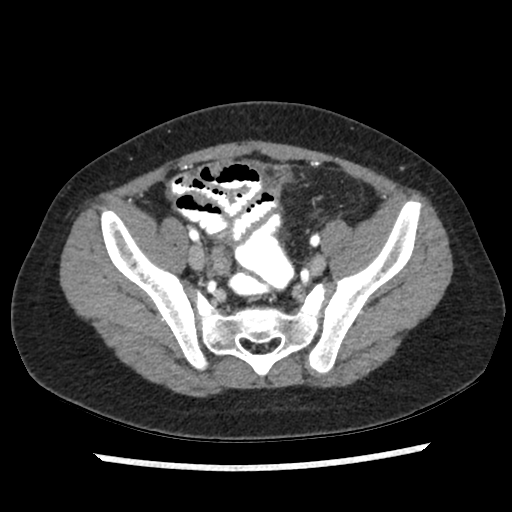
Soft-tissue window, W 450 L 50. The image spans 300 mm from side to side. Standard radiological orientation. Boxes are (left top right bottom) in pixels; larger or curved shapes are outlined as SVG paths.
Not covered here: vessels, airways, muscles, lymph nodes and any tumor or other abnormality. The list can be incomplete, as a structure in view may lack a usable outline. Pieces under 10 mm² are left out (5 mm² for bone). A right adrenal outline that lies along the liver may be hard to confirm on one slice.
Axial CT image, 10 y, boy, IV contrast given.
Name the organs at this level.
Small intestine, large intestine and rectum.
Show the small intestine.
Outline M228 157L289 164L293 182L281 189L280 204L231 248L230 273L217 276L211 268L210 239L199 227L172 211L165 190L169 179L181 170Z.
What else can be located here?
- Large intestine: outline M277 209H280L283 215L277 236L296 271L293 281L282 291L274 289L258 277L241 269L236 264L233 254L234 247Z
- Rectum: outline M237 270H241L262 281L272 290L271 292L250 298H242L237 296L226 285L230 276Z
- Skeleton: outline M105 211H112L121 220L135 244L151 263L178 279L194 315L197 344L205 361L202 368L196 367L187 359L150 296L125 276L111 260L101 225L102 214Z; outline M318 284L324 289V298L316 316L317 328L310 341L275 361L266 373H257L245 360L235 355L216 353L204 342L202 317L197 307L198 292L223 317L253 309H271L287 316H295L308 294Z with a hole M276 336L282 339L281 343L271 353L263 355L251 354L238 341L240 337L267 341Z; outline M409 201L420 204L411 255L398 272L368 296L345 333L332 366L324 372L316 370L310 365L309 356L322 336L324 312L336 291L337 283L365 269L378 256L399 213Z
- Outer skin contour: outline M257 100L307 104L361 122L412 150L450 182L469 212L503 295L501 325L480 375L463 391L389 425L345 435L255 443L194 441L146 433L88 413L49 392L34 379L24 363L12 331L10 312L18 273L56 195L87 164L154 126L202 108Z